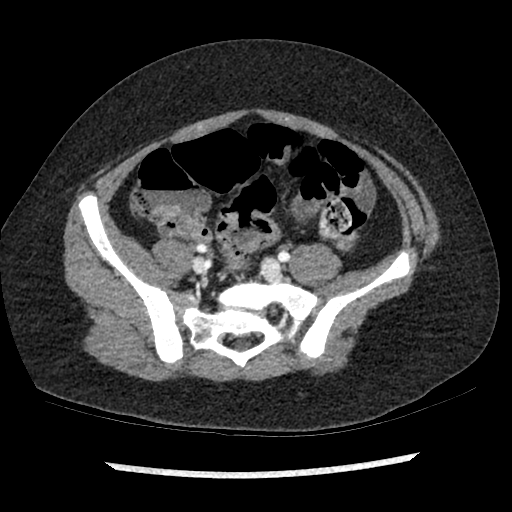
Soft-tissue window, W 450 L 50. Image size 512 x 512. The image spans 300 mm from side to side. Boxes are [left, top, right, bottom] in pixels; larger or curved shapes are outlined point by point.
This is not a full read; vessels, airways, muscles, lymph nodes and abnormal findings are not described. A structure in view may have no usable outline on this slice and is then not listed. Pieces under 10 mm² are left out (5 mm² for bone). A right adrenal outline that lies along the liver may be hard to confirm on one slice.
Axial CT, female, 6 years old, with intravenous contrast.
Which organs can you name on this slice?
Small bowel and large bowel.
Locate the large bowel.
Outline 252,121 274,123 295,130 315,148 319,160 299,178 279,165 261,161 278,191 279,201 272,217 281,236 244,266 230,271 213,240 204,243 160,235 147,220 139,219 131,212 128,196 140,161 153,149 164,146 171,152 175,142 228,126 235,127 244,135 with a hole 208,189 223,198 213,231 206,220 212,203; [318, 195, 367, 251].
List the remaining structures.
Small bowel: outline 325,138 348,145 367,164 376,189 376,198 370,214 347,193 337,193 326,199 313,223 302,223 290,213 288,205 298,188 298,183 322,159 316,142
Bone: outline 88,195 96,198 104,231 112,249 122,263 138,279 166,293 173,306 174,322 182,342 182,356 179,359 167,362 160,358 155,345 151,320 143,300 127,279 102,256 94,245 79,207 81,200; outline 248,283 288,285 313,294 317,301 291,336 289,334 294,318 281,302 271,301 261,309 240,307 242,311 265,319 281,335 278,341 250,357 241,366 212,349 196,348 191,342 192,331 183,322 183,315 190,307 210,315 222,312 226,307 220,301 220,295 236,285 with a hole 224,331 234,335 261,331 265,338 260,344 239,352 216,341; outline 402,252 408,255 409,271 405,275 377,285 348,302 336,314 329,328 323,352 317,357 310,357 304,353 300,348 300,344 315,321 319,311 327,302 336,296 354,292 371,283 380,276
Body surface (skin): outline 247,38 304,42 353,56 398,84 438,126 473,188 497,261 499,304 495,325 485,347 466,368 409,405 364,423 312,432 176,427 91,409 48,394 37,385 26,367 1,298 1,224 66,131 110,88 140,68 175,52 212,42